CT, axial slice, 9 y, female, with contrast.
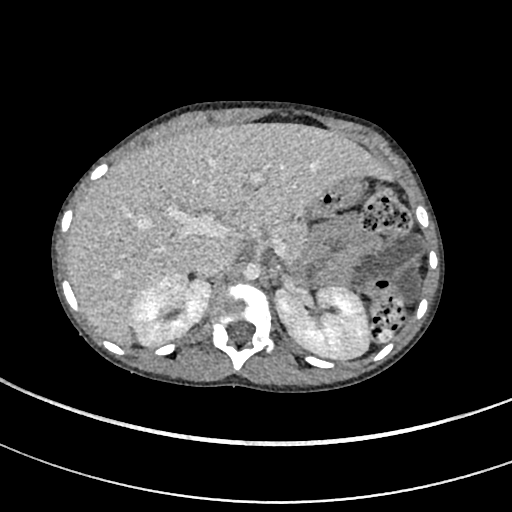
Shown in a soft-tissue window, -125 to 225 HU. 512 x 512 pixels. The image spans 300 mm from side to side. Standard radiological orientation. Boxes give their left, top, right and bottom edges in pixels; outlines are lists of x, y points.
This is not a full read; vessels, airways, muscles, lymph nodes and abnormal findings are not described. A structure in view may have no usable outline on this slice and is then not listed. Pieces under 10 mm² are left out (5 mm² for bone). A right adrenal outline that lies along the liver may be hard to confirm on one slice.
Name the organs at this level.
Liver, right kidney, spinal canal, pancreas, left kidney, small intestine, stomach and large intestine.
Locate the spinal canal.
At left=227, top=320, right=253, bottom=343.
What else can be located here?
- Liver: outline (272, 122) (302, 124) (340, 134) (374, 155) (393, 179) (365, 174) (336, 179) (296, 212) (270, 224) (216, 274) (206, 276) (192, 270) (171, 270) (155, 282) (135, 290) (125, 310) (130, 335) (128, 345) (112, 342) (101, 335) (76, 297) (67, 265) (72, 220) (90, 189) (120, 160) (169, 136) (208, 126)
- Right kidney: outline (173, 273) (180, 273) (188, 280) (199, 279) (207, 282) (210, 286) (209, 303) (198, 321) (184, 334) (162, 345) (146, 347) (138, 341) (130, 327) (128, 318) (130, 302) (136, 293) (156, 285)
- Pancreas: left=268, top=218, right=307, bottom=261
- Left kidney: outline (330, 285) (355, 293) (362, 303) (367, 319) (369, 346) (361, 355) (351, 359) (328, 359) (302, 347) (291, 337) (276, 309) (274, 295) (278, 290) (284, 289) (294, 294) (307, 311) (317, 317) (323, 312) (318, 305) (318, 292)
- Small intestine: outline (355, 212) (363, 232) (380, 237) (414, 232) (423, 236) (425, 252) (419, 268) (421, 281) (413, 304) (408, 303) (399, 287) (384, 276) (370, 279) (358, 291) (334, 282) (306, 287) (289, 273) (287, 266) (305, 254) (310, 229) (315, 224)
- Stomach: left=307, top=177, right=366, bottom=212
- Large intestine: left=360, top=184, right=412, bottom=235; left=364, top=278, right=408, bottom=343
- Bones: left=62, top=211, right=72, bottom=231; left=63, top=281, right=77, bottom=309; left=91, top=164, right=107, bottom=179; left=103, top=341, right=123, bottom=354; left=156, top=344, right=174, bottom=355; outline (238, 284) (251, 286) (265, 296) (270, 316) (268, 337) (272, 342) (272, 347) (268, 350) (268, 346) (265, 345) (260, 350) (254, 352) (238, 369) (236, 369) (231, 358) (214, 344) (213, 332) (214, 325) (221, 324) (228, 338) (226, 345) (231, 346) (238, 352) (244, 349) (251, 349) (254, 346) (252, 338) (256, 326) (244, 316) (248, 304) (243, 298) (236, 298) (230, 293) (230, 288); left=306, top=356, right=333, bottom=368; left=374, top=344, right=392, bottom=360; left=416, top=207, right=428, bottom=226; left=417, top=299, right=427, bottom=318; left=429, top=251, right=437, bottom=268
- Skin surface: outline (219, 100) (294, 102) (351, 114) (384, 130) (411, 161) (437, 221) (443, 248) (443, 284) (435, 313) (423, 334) (404, 355) (383, 371) (353, 385) (314, 393) (270, 393) (244, 387) (174, 385) (136, 375) (113, 364) (88, 344) (68, 318) (54, 284) (51, 241) (58, 213) (73, 186) (102, 155) (149, 121) (182, 106)